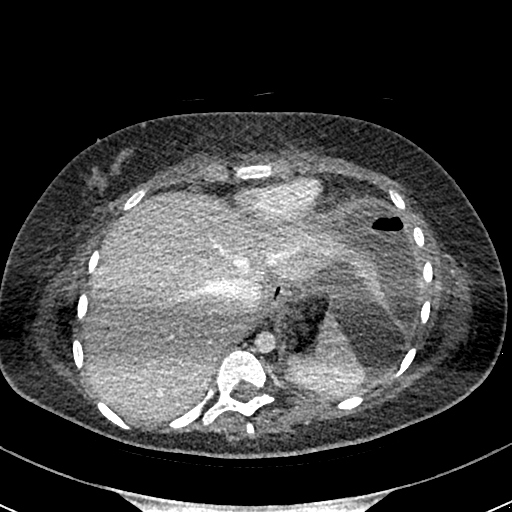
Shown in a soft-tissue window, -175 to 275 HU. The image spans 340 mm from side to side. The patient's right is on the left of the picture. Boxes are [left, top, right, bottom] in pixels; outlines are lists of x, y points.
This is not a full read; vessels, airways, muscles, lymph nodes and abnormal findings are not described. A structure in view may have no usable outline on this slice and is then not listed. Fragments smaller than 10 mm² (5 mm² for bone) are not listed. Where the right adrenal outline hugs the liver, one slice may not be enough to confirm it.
Axial CT, boy aged 13, contrast given.
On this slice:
Liver: outline 175,191 198,192 220,198 270,231 308,222 342,244 364,252 374,262 379,289 393,318 386,314 359,271 348,263 301,281 277,279 261,282 240,277 216,279 205,287 209,296 229,302 247,314 259,306 255,329 243,339 224,346 203,394 189,410 151,425 139,424 120,415 96,394 86,371 84,332 94,276 102,248 116,220 154,196. The heart is at outline 306,176 315,177 321,181 317,199 308,216 288,225 276,228 263,225 247,214 236,201 236,195 244,190 279,184. Spinal canal at [236, 385, 253, 400]. The esophagus is at [262, 282, 287, 313]. Spleen: outline 329,314 337,322 363,370 363,378 359,385 342,399 324,397 291,381 285,375 286,364 291,355 311,356 315,352 324,322. The bones are at [73, 341, 83, 367]; [78, 295, 87, 318]; [88, 251, 99, 272]; outline 100,402 110,409 127,426 127,428 123,428 108,419 100,411 98,407 98,404; [124, 190, 143, 209]; outline 210,390 213,393 210,397 205,400 205,402 200,408 199,414 192,421 179,428 174,428 170,425 171,422 175,419 179,418 202,402; outline 238,350 248,352 259,362 264,372 265,380 258,387 240,378 231,389 229,396 242,403 247,403 253,398 264,394 273,398 273,400 261,405 250,415 227,409 218,414 211,422 204,424 204,415 220,397 221,393 217,383 220,367 225,358; [237, 165, 270, 178]; [247, 424, 253, 433]; [338, 396, 362, 409]; [390, 191, 404, 208]; [396, 349, 415, 376]; [413, 227, 423, 246]; [421, 301, 429, 322]; [423, 262, 432, 282]. The skin surface is at outline 191,112 317,112 347,116 392,130 435,160 454,180 483,224 497,255 509,297 509,316 503,342 493,367 481,383 445,411 384,437 349,447 252,461 132,447 75,425 20,396 0,372 0,282 1,271 28,214 60,171 91,144 140,122.